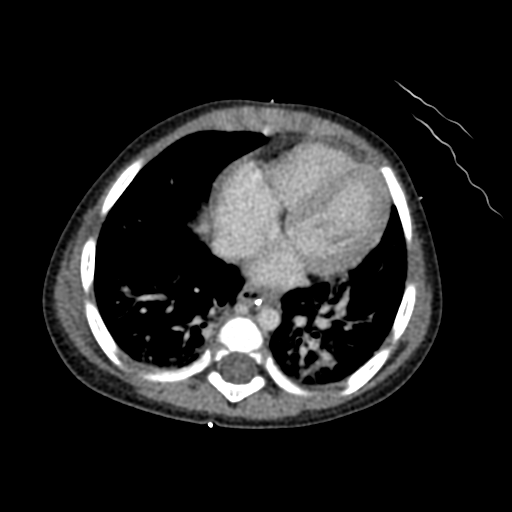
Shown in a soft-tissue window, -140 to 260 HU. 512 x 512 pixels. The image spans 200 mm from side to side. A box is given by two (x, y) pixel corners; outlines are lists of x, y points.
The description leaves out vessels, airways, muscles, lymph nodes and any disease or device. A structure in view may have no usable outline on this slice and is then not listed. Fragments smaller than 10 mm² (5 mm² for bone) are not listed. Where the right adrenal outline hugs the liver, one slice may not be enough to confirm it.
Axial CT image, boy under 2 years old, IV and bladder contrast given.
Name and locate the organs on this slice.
Vertebral canal: outline (233, 352) (248, 355) (251, 357) (255, 364) (255, 373) (253, 377) (246, 383) (234, 383) (227, 381) (220, 374) (221, 361) (228, 354). The right lung is at outline (210, 131) (254, 132) (263, 137) (260, 145) (218, 171) (207, 194) (198, 201) (185, 222) (194, 241) (200, 242) (213, 256) (237, 270) (241, 286) (224, 303) (213, 297) (204, 313) (197, 313) (188, 321) (171, 326) (171, 330) (181, 335) (180, 349) (176, 354) (159, 361) (145, 348) (133, 355) (113, 336) (98, 306) (94, 274) (100, 232) (111, 209) (145, 166) (182, 138) with a hole (122, 285) (127, 285) (136, 294) (163, 292) (176, 300) (175, 307) (166, 314) (166, 302) (135, 304) (119, 290); (184, 330)-(201, 353); area 31.8 cm². Left lung: outline (394, 208) (405, 241) (406, 275) (399, 306) (383, 341) (351, 373) (335, 381) (319, 380) (321, 370) (329, 368) (335, 361) (331, 352) (311, 333) (329, 328) (344, 315) (350, 296) (346, 288) (339, 292) (334, 303) (324, 301) (311, 318) (298, 314) (291, 319) (302, 339) (296, 350) (297, 371) (286, 373) (269, 344) (272, 334) (283, 321) (282, 298) (291, 290) (321, 282) (337, 292) (348, 274) (378, 244); area 15.3 cm². Heart: outline (285, 136) (331, 138) (355, 148) (381, 174) (391, 205) (381, 235) (353, 267) (324, 281) (275, 290) (248, 281) (238, 266) (212, 252) (209, 199) (213, 181) (225, 168) (251, 151); area 33.3 cm². Esophagus at (237, 288)-(273, 312). Bone: (80, 240)-(94, 290); outline (88, 303) (96, 309) (105, 328) (115, 344) (114, 354) (119, 361) (118, 364) (114, 362) (106, 354) (92, 332) (86, 315) (86, 305); outline (136, 162) (139, 162) (140, 166) (134, 176) (111, 206) (105, 212) (103, 212) (102, 207) (104, 201) (112, 186) (123, 172); outline (206, 351) (209, 351) (210, 356) (207, 364) (201, 370) (183, 379) (175, 381) (160, 381) (156, 379) (153, 380) (147, 377) (151, 374) (154, 375) (161, 374) (164, 372) (178, 372) (185, 368) (189, 368) (198, 362); outline (212, 372) (216, 372) (224, 381) (231, 384) (247, 384) (256, 376) (262, 378) (264, 383) (260, 388) (249, 395) (237, 401) (231, 401) (208, 379) (208, 376); outline (237, 317) (247, 318) (250, 320) (255, 325) (261, 335) (260, 345) (252, 350) (254, 353) (258, 353) (260, 355) (261, 357) (259, 362) (248, 352) (237, 350) (231, 351) (220, 340) (221, 329) (230, 320); outline (268, 358) (271, 359) (276, 369) (288, 381) (304, 393) (292, 393) (280, 386) (272, 377) (266, 367) (266, 361); outline (383, 350) (387, 350) (388, 353) (385, 360) (377, 371) (355, 391) (347, 394) (343, 393) (348, 387) (348, 380) (350, 377) (375, 355); outline (383, 167) (387, 167) (391, 170) (404, 195) (411, 225) (411, 236) (409, 239) (406, 237) (404, 227) (402, 225) (402, 221) (400, 218) (400, 214) (394, 203) (386, 179) (381, 170); (394, 285)-(415, 339). Body surface (skin): outline (231, 100) (311, 105) (345, 115) (383, 139) (410, 176) (428, 224) (439, 267) (440, 319) (430, 349) (414, 373) (389, 396) (371, 406) (325, 422) (287, 428) (232, 428) (178, 420) (128, 406) (96, 392) (65, 365) (49, 335) (43, 309) (43, 290) (50, 259) (67, 222) (90, 187) (115, 158) (147, 130) (188, 109).